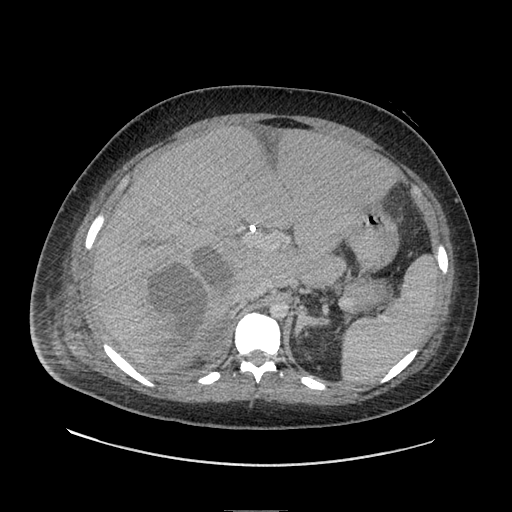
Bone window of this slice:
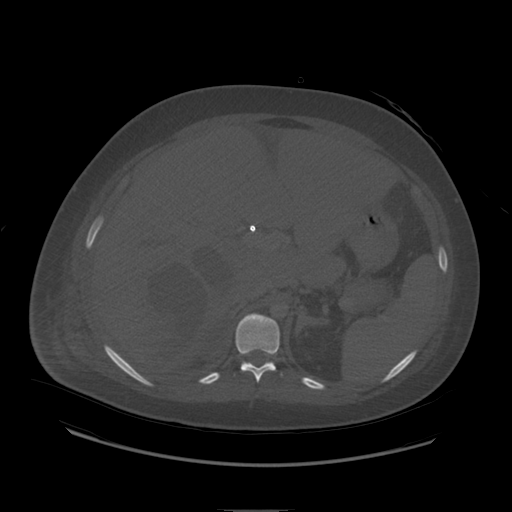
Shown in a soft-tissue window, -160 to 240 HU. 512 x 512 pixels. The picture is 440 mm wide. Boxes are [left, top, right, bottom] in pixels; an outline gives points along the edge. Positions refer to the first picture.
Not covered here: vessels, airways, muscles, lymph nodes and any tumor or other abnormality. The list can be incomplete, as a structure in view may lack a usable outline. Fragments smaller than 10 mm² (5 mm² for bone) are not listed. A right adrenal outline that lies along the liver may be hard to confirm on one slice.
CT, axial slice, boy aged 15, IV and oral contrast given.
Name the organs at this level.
Spinal canal, liver, spleen, stomach, pancreas, right adrenal gland and left adrenal gland.
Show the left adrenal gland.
Outline 299,309 304,310 310,316 324,318 326,320 325,324 305,325 298,333 298,335 296,335 295,326 297,321 297,311; 3.0 cm².
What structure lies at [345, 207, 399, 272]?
Stomach.
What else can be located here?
Spinal canal: [248, 350, 265, 365]
Liver: outline 227,126 249,128 261,141 274,165 277,164 280,133 287,129 300,129 360,148 390,165 399,178 355,219 336,246 334,256 346,265 338,279 317,287 298,281 258,295 221,317 189,363 169,373 152,373 135,364 114,344 98,318 90,285 94,251 118,202 154,160 178,144; 339.1 cm²
Spleen: outline 426,253 430,253 435,261 436,285 431,312 418,340 379,378 366,383 345,382 341,373 344,332 361,318 382,313 398,296 410,264; 47.4 cm²
Pancreas: [342, 276, 392, 313]; 10.4 cm²
Right adrenal gland: outline 228,315 231,315 231,320 228,326 225,345 221,354 212,363 201,360 198,356 200,349 215,328; 6.0 cm²
Bones: outline 98,217 101,217 103,221 91,246 88,248 86,246 86,238 88,231 93,222; outline 105,345 109,346 152,385 146,385 142,383 121,369 106,353 104,349; [199, 372, 219, 384]; [235, 313, 279, 354]; outline 243,361 250,362 256,367 261,366 267,361 271,361 275,366 275,370 265,371 261,375 259,381 256,381 254,375 250,371 242,371 240,369 240,366; [301, 377, 324, 389]; outline 414,350 416,350 415,355 402,370 389,379 382,381 388,372 400,360; [437, 247, 447, 272]
Skin surface: outline 238,84 332,92 386,108 420,133 449,175 475,239 479,293 473,326 461,356 445,379 419,401 382,417 331,427 279,431 197,427 132,413 76,391 54,379 38,359 29,323 34,275 54,218 78,177 125,124 151,106 184,92